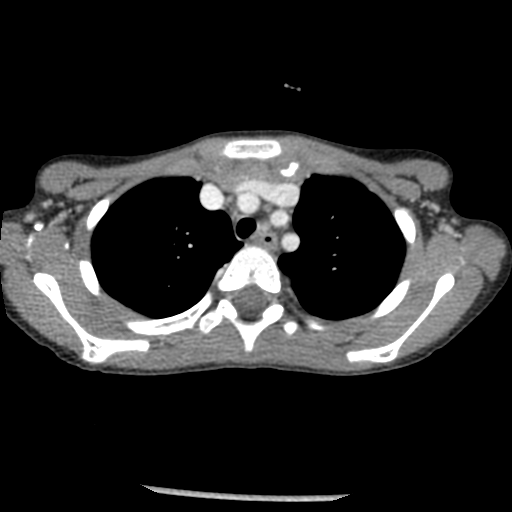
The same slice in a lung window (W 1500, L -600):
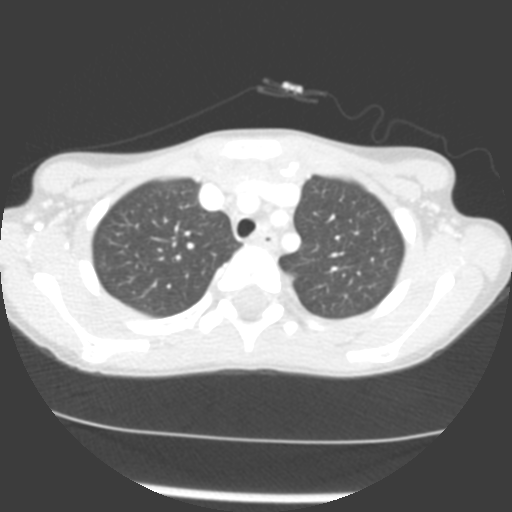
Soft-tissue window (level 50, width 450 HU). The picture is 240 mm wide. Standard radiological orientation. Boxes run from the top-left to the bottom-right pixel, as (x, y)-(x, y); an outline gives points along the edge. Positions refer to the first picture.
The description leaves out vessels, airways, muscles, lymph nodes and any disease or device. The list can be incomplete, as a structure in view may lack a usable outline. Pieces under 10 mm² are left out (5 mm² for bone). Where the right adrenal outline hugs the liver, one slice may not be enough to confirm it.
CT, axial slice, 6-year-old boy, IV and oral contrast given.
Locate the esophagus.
At (252, 229)-(278, 251).
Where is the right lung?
Outline (174, 177) (188, 177) (200, 183) (199, 203) (206, 210) (220, 210) (229, 217) (233, 235) (241, 246) (216, 270) (197, 302) (173, 315) (151, 317) (120, 302) (103, 288) (92, 263) (92, 236) (109, 208) (129, 190) (148, 180).
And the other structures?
- Thymus: (226, 160)-(269, 185)
- Vertebral canal: (234, 284)-(265, 316)
- Left lung: outline (313, 174) (350, 178) (362, 184) (387, 207) (405, 242) (405, 255) (392, 289) (375, 307) (359, 315) (326, 319) (308, 312) (299, 302) (290, 278) (278, 265) (282, 254) (293, 252) (300, 245) (292, 217) (302, 185)
- Bone: outline (37, 273) (46, 273) (54, 278) (68, 313) (87, 333) (101, 339) (145, 340) (149, 344) (147, 349) (145, 351) (125, 350) (114, 352) (104, 360) (97, 362) (85, 359) (83, 357) (84, 346) (76, 331) (64, 319) (51, 300) (34, 283) (33, 279); (79, 261)-(98, 294); (87, 199)-(108, 228); outline (207, 294) (209, 294) (210, 296) (210, 302) (191, 327) (173, 331) (168, 334) (149, 335) (137, 333) (127, 324) (128, 322) (132, 321) (159, 320) (181, 314) (197, 304); outline (223, 299) (226, 299) (235, 309) (237, 314) (235, 320) (245, 325) (253, 325) (259, 322) (263, 318) (262, 314) (264, 311) (275, 303) (279, 304) (283, 310) (278, 319) (267, 325) (256, 336) (252, 348) (247, 350) (239, 330) (234, 323) (225, 316) (223, 316) (220, 322) (209, 331) (204, 332) (200, 329) (199, 324) (202, 317) (210, 312) (213, 312) (217, 308) (220, 301); (218, 247)-(280, 293); (223, 140)-(281, 158); (284, 165)-(295, 175); (284, 322)-(296, 334); (310, 323)-(321, 329); outline (446, 273) (450, 273) (453, 276) (453, 285) (438, 300) (429, 313) (403, 341) (397, 351) (396, 356) (393, 359) (384, 362) (370, 360) (350, 361) (348, 359) (347, 354) (351, 351) (359, 351) (385, 346) (402, 336) (429, 305) (433, 297) (437, 281); outline (405, 280) (408, 280) (409, 284) (405, 295) (401, 301) (391, 311) (386, 314) (374, 317) (383, 301) (401, 282); (395, 209)-(415, 242)
- Body surface (skin): outline (234, 130) (294, 131) (353, 146) (418, 149) (438, 156) (451, 173) (452, 198) (456, 207) (464, 214) (490, 222) (510, 235) (510, 281) (477, 317) (430, 355) (404, 367) (363, 375) (335, 376) (262, 368) (168, 375) (97, 372) (61, 359) (16, 325) (1, 302) (1, 216) (29, 196) (37, 174) (46, 163) (67, 154) (154, 152) (209, 134)